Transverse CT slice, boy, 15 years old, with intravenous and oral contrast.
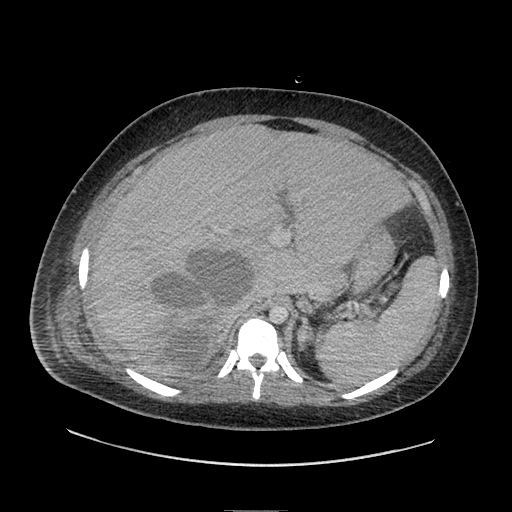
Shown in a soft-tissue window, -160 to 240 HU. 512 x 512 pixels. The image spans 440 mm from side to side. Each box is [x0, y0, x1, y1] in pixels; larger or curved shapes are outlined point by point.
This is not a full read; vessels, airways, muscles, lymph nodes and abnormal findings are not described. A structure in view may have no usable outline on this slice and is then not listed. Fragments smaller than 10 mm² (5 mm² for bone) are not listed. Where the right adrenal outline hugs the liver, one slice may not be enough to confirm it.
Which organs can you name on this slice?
Liver, spinal canal, left adrenal gland, spleen and stomach.
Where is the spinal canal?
Outline 255,353 263,355 265,359 264,363 259,367 253,365 250,361 250,356.
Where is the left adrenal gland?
Outline 302,316 307,318 315,338 303,350 300,351 297,333 302,323; 3.0 cm².
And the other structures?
- Liver: outline 247,124 322,136 351,146 388,167 408,187 414,200 377,224 345,262 341,268 347,273 349,283 338,296 330,301 315,302 307,294 290,292 259,299 241,313 213,358 197,375 184,381 157,379 125,359 104,334 90,289 94,250 118,205 167,153 196,138; 374.3 cm²
- Spleen: outline 427,255 435,258 437,294 427,325 415,345 398,362 375,377 352,384 337,384 329,380 317,357 321,335 342,321 378,318 398,295 409,266; 56.7 cm²
- Stomach: outline 382,224 390,231 395,242 396,253 393,263 389,270 370,289 362,293 353,294 352,277 358,254 368,238; 14.5 cm²
- Bones: outline 85,249 88,253 88,270 85,284 82,287 79,280 79,264 82,252; outline 128,369 169,388 178,390 178,392 173,395 167,396 159,394 137,382 128,373; outline 255,318 263,320 273,327 277,338 278,352 285,354 290,365 302,380 300,382 293,380 279,363 277,364 278,368 274,371 260,371 267,358 261,353 256,352 248,357 248,361 254,367 257,375 263,374 257,398 252,395 255,384 252,372 249,369 238,369 237,364 240,360 238,358 225,375 218,376 230,352 237,350 240,328 248,320; outline 392,370 397,371 394,376 383,385 364,394 356,396 354,398 346,398 343,396 344,394 352,392 368,382; outline 444,270 447,272 449,279 447,291 443,297 439,292 439,286 440,276
- Skin surface: outline 234,87 305,90 370,104 413,129 443,163 473,233 477,254 477,302 471,331 459,360 445,380 424,398 386,415 346,425 290,431 234,431 184,425 127,411 60,383 41,364 30,335 32,289 52,226 77,181 111,140 148,110 185,94